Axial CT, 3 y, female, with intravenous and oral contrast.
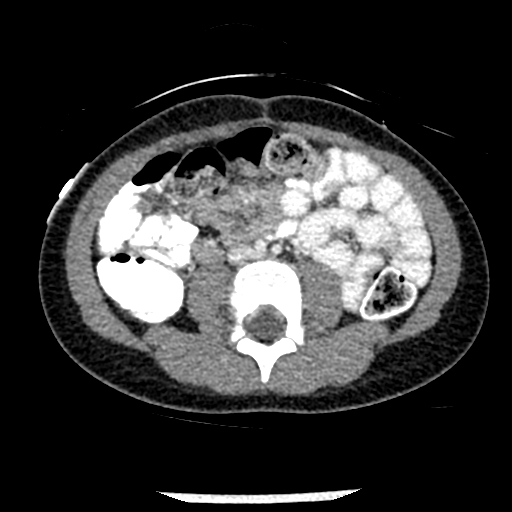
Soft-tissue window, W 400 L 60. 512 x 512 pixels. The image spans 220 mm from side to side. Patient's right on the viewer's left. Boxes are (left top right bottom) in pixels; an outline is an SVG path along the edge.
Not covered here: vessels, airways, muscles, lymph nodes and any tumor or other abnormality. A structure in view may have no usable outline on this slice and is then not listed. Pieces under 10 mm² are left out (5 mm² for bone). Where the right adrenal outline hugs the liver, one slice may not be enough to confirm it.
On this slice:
[{"structure": "small intestine", "location": ["outline M328 146L361 152L389 171L411 195L427 226L433 253L431 278L424 288L420 289L408 275L388 262L362 296L356 313H350L342 306L338 275L304 255L288 240L258 238L232 244L225 250L223 264L198 265L186 275L168 254L149 245H125L94 256L97 225L105 206L136 170L160 150L185 149L165 184L168 193L185 206L197 200L219 197L235 178L250 181L283 178L318 180L326 168L323 150Z"]},
{"structure": "large intestine", "location": ["outline M127 247L156 249L176 266L183 283V299L179 310L171 317L156 323L140 321L126 313L101 286L96 273L97 261L114 250Z", "outline M258 124L303 136L322 155V174L315 179L235 176L220 194L184 204L170 193L168 180L192 147Z", "(358 264 418 321)"]},
{"structure": "skeleton", "location": ["outline M264 260L286 264L295 273L301 294L300 325L303 329L302 343L297 344L294 351L282 354L274 362L266 381L262 380L260 367L254 358L239 351L237 343L232 340L237 318L236 310L230 302L234 280L240 269Z with a hole M266 303L276 307L287 320L285 336L270 346L246 337L241 327V321L246 314Z"]},
{"structure": "outer skin contour", "location": ["outline M209 94H303L341 102L385 125L447 179L477 226L487 259L489 282L487 306L480 329L469 348L449 369L408 393L352 410L316 414H199L159 407L125 395L93 377L67 354L47 321L38 275L47 221L60 192L84 165L159 109L181 99Z"]}]